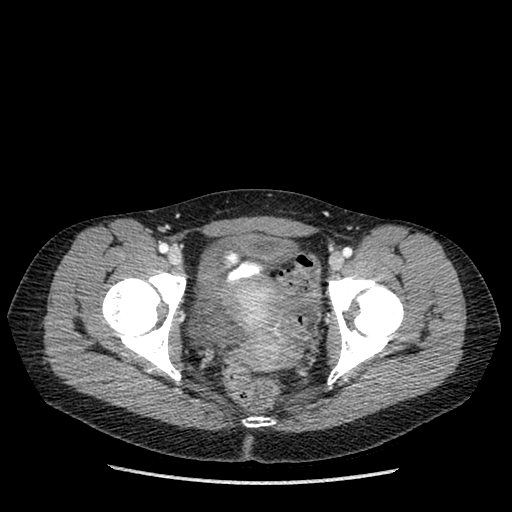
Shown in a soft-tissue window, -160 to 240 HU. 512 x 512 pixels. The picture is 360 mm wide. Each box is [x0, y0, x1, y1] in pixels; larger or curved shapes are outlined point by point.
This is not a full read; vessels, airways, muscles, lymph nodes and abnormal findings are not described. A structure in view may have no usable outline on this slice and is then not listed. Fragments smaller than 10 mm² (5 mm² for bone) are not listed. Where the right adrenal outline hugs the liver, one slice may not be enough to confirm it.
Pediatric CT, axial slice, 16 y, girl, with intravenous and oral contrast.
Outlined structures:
- Right femoral head: [103, 279, 159, 335]
- Urinary bladder: outline 240,234 263,234 282,237 294,241 296,245 278,261 269,261 237,251 223,252 220,255 221,272 215,297 212,301 201,301 196,295 196,284 199,264 204,250 216,240
- Uterus and cervix: outline 254,275 274,281 283,296 288,324 298,351 297,360 291,367 256,371 238,358 238,327 222,309 219,295 228,282
- Rectum: [222, 363, 280, 413]
- Small intestine: [225, 254, 262, 279]
- Large intestine: [276, 250, 321, 300]; [290, 310, 310, 334]
- Left femoral head: [354, 287, 402, 337]
- Other bones: outline 158,271 179,275 185,279 184,291 173,315 172,324 168,332 169,360 179,372 180,378 178,380 175,380 143,356 138,356 137,353 125,346 118,335 115,335 119,332 136,336 150,329 157,329 164,323 169,310 168,304 160,297 161,294 157,288 149,281 149,277 157,274; [242, 415, 276, 429]; outline 350,276 355,276 355,279 372,279 376,285 359,296 357,294 350,302 348,308 341,312 346,327 350,331 355,330 362,336 383,338 390,335 392,337 380,351 337,377 331,384 328,384 328,378 338,362 341,350 341,334 335,319 336,316 328,286 331,280
- Outer skin contour: outline 244,188 304,194 355,212 417,224 455,243 481,274 499,317 495,344 467,398 444,415 372,449 323,461 281,464 194,461 163,455 102,433 49,404 24,363 9,317 16,289 39,250 57,233 84,220 151,210 213,192